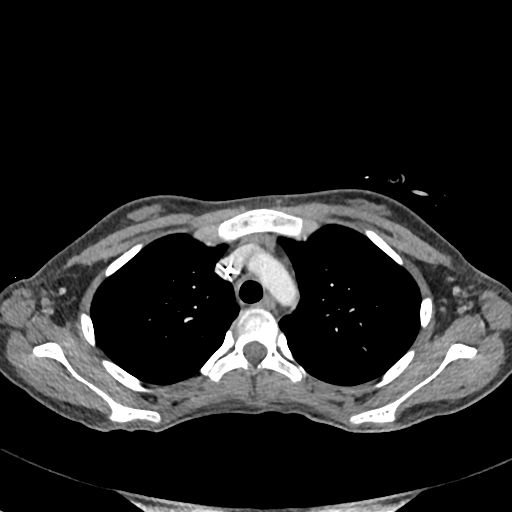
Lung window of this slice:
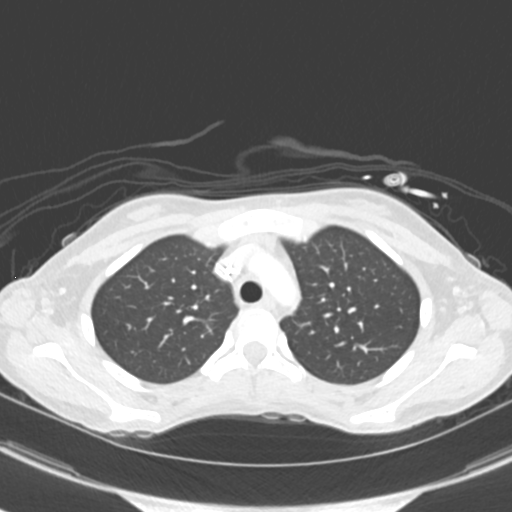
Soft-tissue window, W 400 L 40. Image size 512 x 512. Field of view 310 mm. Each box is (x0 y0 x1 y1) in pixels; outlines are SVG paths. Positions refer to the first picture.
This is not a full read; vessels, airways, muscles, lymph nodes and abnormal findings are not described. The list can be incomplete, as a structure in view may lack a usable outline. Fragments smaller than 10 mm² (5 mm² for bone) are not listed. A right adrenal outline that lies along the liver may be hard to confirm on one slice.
CT, axial slice, 15 y, female, with contrast.
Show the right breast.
Outline M151 204H160L163 207L164 212L157 217L146 221H133L126 217V214L130 211Z.
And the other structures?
Right lung: outline M171 234H186L208 248L224 246L213 266V273L231 285L238 311L221 344L192 375L172 383H151L128 372L106 354L96 338L90 309L96 291L107 278L149 244Z
Thymus: outline M255 234L272 235L274 237L273 250L271 251L263 243L255 241L238 244V242L242 238Z
Spinal canal: outline M251 342L259 343L265 348V353L263 357L257 361H251L248 359L244 352L245 346Z
Esophagus: (259 294 275 309)
Left lung: outline M330 224L354 230L374 244L413 279L421 299L419 328L406 351L380 375L354 385L330 383L309 373L292 354L279 325L300 302L296 272L281 239L305 242Z
Left breast: outline M346 198H358L378 204L384 203L389 208L393 216L387 217L378 215L353 207L344 202Z
Bones: outline M49 342L56 343L61 348L67 362L80 377L102 391L116 403L134 409L156 412L159 415V419L157 421L137 417L126 421H116L111 419L112 409L98 393L87 384L77 379L60 361L52 357L37 356L33 353V349L36 346Z; outline M83 314L86 315L91 321L94 340L93 344H91L83 334L81 328V316Z; outline M104 361L116 365L134 377L144 390H134L118 381L105 368L103 364Z; outline M137 245L141 246L133 256L113 272L108 275L106 274V270L114 261Z; outline M253 309L263 310L274 319L277 334L284 336L291 359L283 353L277 344L275 350L289 363L298 369L302 368L304 372L300 379L293 381L283 373L262 367L261 363L267 355V348L258 340L248 341L242 348L243 356L247 361L246 368L240 366L228 370L217 381L202 373V367L222 345L228 331L231 332L233 343L218 359L225 357L235 349L238 338L245 332L244 324L240 320L247 311Z; outline M257 209L274 210L301 219V228L299 233L297 235H292L274 229L259 230L250 231L234 237L228 236L225 238L218 233L219 226L225 221L237 215Z; outline M458 343L474 348L476 350L475 355L471 358H457L447 363L433 378L412 392L399 403L393 413L394 418L391 421H361L355 423L351 420L352 416L383 407L399 399L428 378L440 366L449 348L453 344Z; outline M367 231H371L380 237L399 256L401 259V263L396 261L379 247L367 235Z; outline M410 351L413 352V356L406 367L392 380L386 384L378 386V384L383 380L385 374L402 357Z; (420 298 431 326)
Skin surface: outline M342 188L372 190L401 202L477 268L510 287L509 378L471 405L453 413L396 431L359 433L299 415L275 412L220 413L160 431H101L56 413L1 375V289L33 274L123 204L163 194L229 200Z